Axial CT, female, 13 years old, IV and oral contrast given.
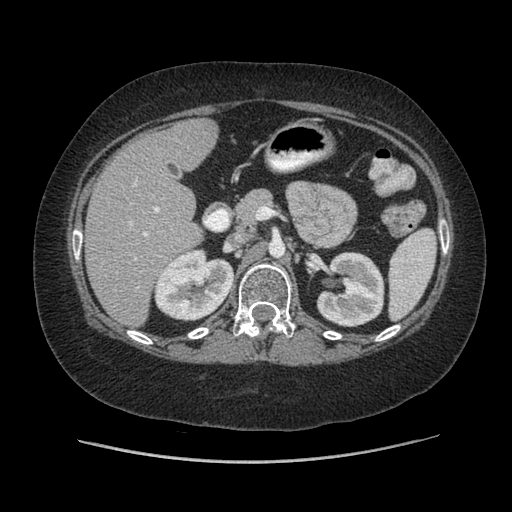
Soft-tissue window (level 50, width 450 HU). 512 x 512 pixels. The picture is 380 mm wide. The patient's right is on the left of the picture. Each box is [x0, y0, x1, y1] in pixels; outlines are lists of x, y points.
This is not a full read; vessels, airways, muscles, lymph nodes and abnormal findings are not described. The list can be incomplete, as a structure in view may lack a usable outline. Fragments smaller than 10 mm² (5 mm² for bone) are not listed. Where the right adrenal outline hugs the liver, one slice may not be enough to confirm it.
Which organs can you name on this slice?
Liver, right kidney, gallbladder, duodenum, pancreas, vertebral canal, stomach, small bowel, left kidney, large bowel and spleen.
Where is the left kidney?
Outline 343,252 357,252 367,256 377,267 383,279 383,305 380,312 369,321 354,326 340,325 328,320 317,307 320,293 324,289 332,290 336,286 338,279 332,272 330,263 336,255.
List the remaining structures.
Liver: outline 198,117 210,118 218,124 218,136 210,152 190,171 184,170 174,159 167,159 163,166 171,180 193,193 196,207 192,221 201,228 203,240 175,255 157,273 146,323 141,327 124,325 102,307 86,271 85,229 92,188 111,158 134,137 165,124
Right kidney: outline 195,250 202,250 206,260 226,261 233,270 231,286 222,301 209,313 194,319 172,317 162,311 156,303 156,282 171,261 186,252
Gallbladder: [165, 161, 181, 179]
Duodenum: [202, 202, 233, 232]
Pancreas: [237, 188, 273, 225]
Vertebral canal: [252, 305, 275, 321]
Stomach: outline 300,120 313,120 324,126 333,137 333,151 325,158 295,171 288,173 275,171 265,161 266,144 279,129
Small bowel: outline 297,180 330,184 351,195 357,209 357,218 346,240 331,247 318,247 305,243 300,238 285,196 286,186
Large bowel: [364, 146, 415, 197]; [381, 199, 426, 237]
Spleen: outline 420,227 431,227 436,234 435,263 428,283 413,308 400,321 391,321 388,318 390,259 401,242
Bone: [72, 230, 81, 258]; outline 129,330 133,330 143,334 151,341 151,343 143,343 135,340 129,335; [188, 327, 207, 338]; outline 261,264 277,266 285,274 290,285 287,312 289,321 294,325 292,337 288,337 282,330 276,329 272,322 276,314 275,310 266,303 259,303 252,308 252,324 258,330 256,335 251,336 245,332 238,336 232,334 232,326 240,301 239,287 242,278 253,266; [324, 331, 341, 339]; outline 396,325 398,325 399,328 393,335 385,339 376,339 377,336 383,331; [440, 219, 450, 252]
Body surface (skin): outline 198,62 295,62 363,72 405,93 445,137 469,177 481,212 485,236 485,278 471,333 455,362 430,388 389,411 354,421 304,431 233,431 133,415 89,394 61,366 44,335 34,290 34,235 48,181 74,135 111,94 146,74